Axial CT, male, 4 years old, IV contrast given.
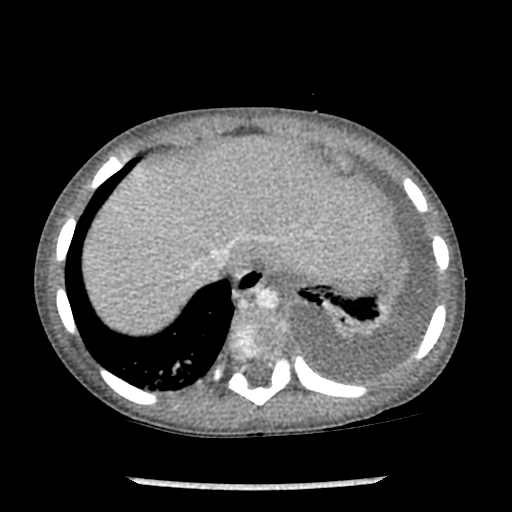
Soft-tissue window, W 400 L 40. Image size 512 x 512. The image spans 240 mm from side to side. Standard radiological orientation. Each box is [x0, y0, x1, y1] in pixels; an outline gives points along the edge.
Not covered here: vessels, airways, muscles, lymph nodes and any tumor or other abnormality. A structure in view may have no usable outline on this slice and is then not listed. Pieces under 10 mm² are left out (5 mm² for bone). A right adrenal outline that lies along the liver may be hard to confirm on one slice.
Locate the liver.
Outline 250,136 271,136 299,142 337,156 360,170 378,188 391,209 398,245 398,260 394,268 367,290 351,294 262,259 238,259 198,286 175,315 151,331 125,332 106,324 95,311 86,291 83,253 98,218 130,173 141,163 157,156.
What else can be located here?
Spinal canal: [245, 359, 272, 384]
Right lung: outline 130,163 133,163 94,212 81,241 79,272 87,301 97,319 110,332 146,340 162,334 181,317 187,316 189,303 203,288 225,282 233,310 221,347 203,373 195,374 190,369 194,364 191,358 194,353 191,352 182,359 177,357 168,371 160,368 151,381 138,385 131,383 105,367 90,352 74,318 66,287 66,262 76,227 96,191
Esophagus: [234, 266, 267, 293]
Bones: outline 69,219 72,219 75,223 73,233 64,257 59,260 56,255 57,240 61,229; outline 59,290 62,290 64,292 69,304 74,325 74,330 72,332 69,331 64,325 57,308 56,297; [92, 157, 121, 187]; outline 102,371 108,372 131,386 153,395 155,397 155,400 150,404 140,404 124,397 115,391 106,382 102,376; [214, 369, 220, 379]; outline 281,360 284,360 289,366 289,380 281,389 278,390 262,404 256,404 230,388 229,382 236,373 240,373 245,378 247,387 249,389 255,389 258,387 265,389 269,388 272,385 271,378 274,368 277,362; [232, 331, 259, 359]; outline 298,356 313,372 319,376 336,383 362,387 365,390 362,394 356,397 344,397 332,396 307,388 301,382 295,369 296,358; [404, 179, 426, 211]; outline 439,306 442,306 445,311 444,324 440,334 427,353 418,358 416,356 424,339 432,316; [433, 236, 448, 269]
Skin surface: outline 234,106 311,110 357,122 385,138 408,157 440,199 455,232 463,264 463,322 444,368 410,401 369,419 318,433 235,438 182,435 148,427 121,415 84,387 54,350 36,305 34,268 45,222 68,182 106,143 142,122 185,110